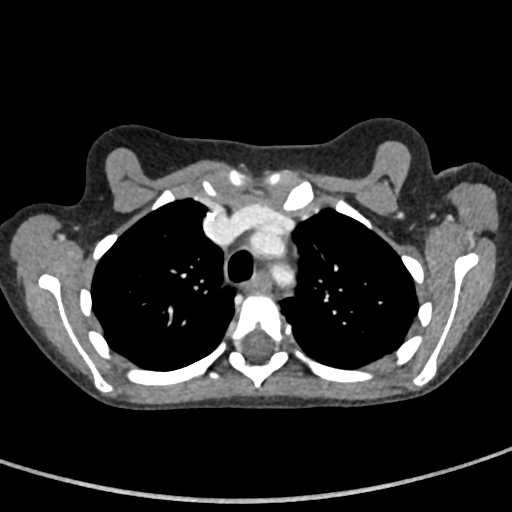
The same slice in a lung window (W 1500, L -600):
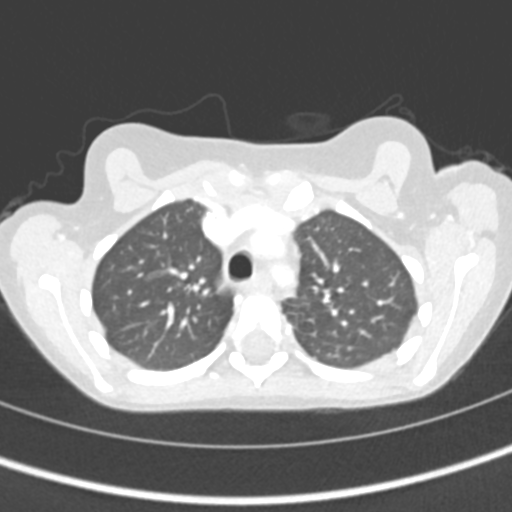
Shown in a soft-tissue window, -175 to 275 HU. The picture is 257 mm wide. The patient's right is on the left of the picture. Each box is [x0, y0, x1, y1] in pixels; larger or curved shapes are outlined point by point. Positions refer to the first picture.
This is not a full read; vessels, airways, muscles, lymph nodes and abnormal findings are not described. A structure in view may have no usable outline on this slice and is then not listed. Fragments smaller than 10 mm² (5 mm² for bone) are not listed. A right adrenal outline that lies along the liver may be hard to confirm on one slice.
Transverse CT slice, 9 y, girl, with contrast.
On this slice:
[{"structure": "right lung", "location": ["outline 184,200 192,200 205,209 201,216 201,231 221,253 221,278 217,291 231,291 233,313 218,343 206,355 172,369 149,369 117,351 108,342 106,329 92,306 92,283 100,261 121,236 159,208 with a hole 169,267 187,271 188,276 182,280 169,273 with a hole 201,277 206,281 197,292 187,289 188,284 196,283 with a hole 169,303 174,306 174,322 166,329 167,316 160,312"], "area": "41.6 cm²"},
{"structure": "spinal canal", "location": ["[242, 330, 274, 362]"]},
{"structure": "esophagus", "location": ["[251, 270, 271, 290]"]},
{"structure": "left lung", "location": ["outline 324,210 332,210 358,222 382,240 407,271 417,303 417,310 401,342 390,351 355,367 329,365 309,355 298,342 294,326 282,310 283,302 294,298 298,287 302,255 294,233 303,222 with a hole 313,240 324,253 327,266 311,246 with a hole 324,289 330,290 328,304 321,300"], "area": "36.1 cm²"},
{"structure": "bones", "location": ["outline 44,274 53,276 58,280 60,285 61,304 67,322 81,348 93,363 101,378 111,387 111,390 105,392 96,386 94,376 90,367 72,341 63,323 55,296 48,289 40,287 38,283 40,277", "[80, 289, 91, 315]", "[89, 331, 109, 358]", "[93, 234, 116, 259]", "outline 223,343 225,345 224,349 205,370 202,373 187,380 174,384 147,385 136,383 128,377 128,374 132,370 170,372 184,368 205,358", "[152, 190, 174, 209]", "[229, 171, 242, 185]", "outline 233,352 238,352 243,357 244,364 250,367 264,366 268,364 272,356 277,352 285,352 287,358 278,368 264,378 257,387 255,386 251,378 232,365 229,358 230,354", "[232, 296, 281, 341]", "[270, 174, 279, 183]", "[283, 181, 313, 210]", "outline 297,351 312,362 339,370 363,372 369,374 370,377 368,379 353,382 327,380 315,373 310,365 296,354", "outline 339,201 342,201 355,210 366,219 371,226 369,227 359,220 338,211 336,209 336,205", "outline 416,336 419,336 421,338 421,341 416,350 407,361 399,364 397,354 398,350 409,339", "[402, 256, 423, 282]", "outline 470,253 474,253 478,257 478,260 476,264 471,267 462,278 459,287 459,293 457,295 457,304 453,318 436,358 435,373 426,382 421,385 418,385 414,383 414,379 421,373 436,348 450,316 455,292 455,261 458,258", "[418, 302, 431, 325]"]},
{"structure": "skin surface", "location": ["outline 375,118 399,120 412,127 440,166 476,163 510,177 511,181 510,299 466,361 442,384 423,395 358,407 172,410 115,407 90,396 64,375 37,347 1,298 1,220 33,204 61,204 74,200 82,191 92,146 113,128 141,125 192,138 288,145 322,142 360,122"]}]